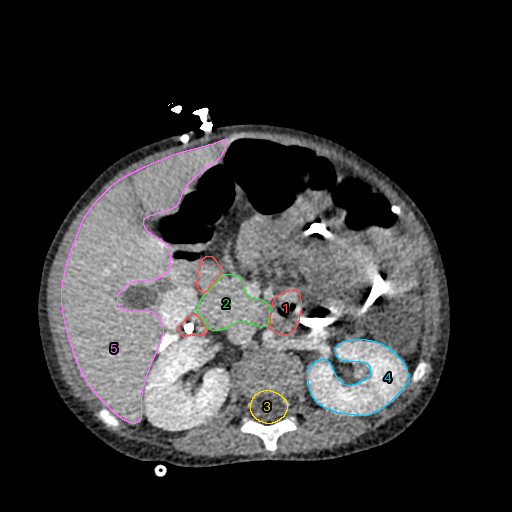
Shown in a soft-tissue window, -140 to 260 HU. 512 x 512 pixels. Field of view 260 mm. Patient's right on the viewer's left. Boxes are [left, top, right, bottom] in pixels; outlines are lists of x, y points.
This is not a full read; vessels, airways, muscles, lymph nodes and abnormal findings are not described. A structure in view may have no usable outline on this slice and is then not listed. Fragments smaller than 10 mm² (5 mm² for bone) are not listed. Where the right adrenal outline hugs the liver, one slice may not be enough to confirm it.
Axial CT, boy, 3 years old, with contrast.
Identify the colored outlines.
1: duodenum
2: pancreas
3: spinal canal
4: left kidney
5: liver
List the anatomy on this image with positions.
Liver at outline 226,138 221,156 186,186 175,207 143,220 146,229 168,246 170,266 156,279 133,281 117,296 117,303 124,310 152,311 163,325 163,334 142,389 141,418 135,423 128,422 114,413 92,390 72,351 61,306 61,287 68,255 88,210 119,179 170,155. Gallbladder: outline 136,281 153,282 156,285 160,296 159,301 154,308 142,310 128,310 123,308 119,304 118,297 120,293 130,284. Right kidney at outline 190,336 209,337 213,340 213,346 205,361 184,375 183,386 195,387 208,368 217,366 223,368 229,376 227,393 218,410 203,423 186,430 164,429 152,423 144,413 146,379 153,363 167,347. Large intestine: outline 246,134 299,142 333,156 382,190 392,203 391,209 399,215 397,224 392,228 370,225 360,232 351,231 339,220 331,199 317,190 306,191 285,211 262,215 240,190 234,205 217,228 214,241 199,260 194,279 199,293 195,310 177,325 180,336 159,351 165,327 155,311 161,299 156,281 170,270 171,251 170,246 151,232 144,221 175,209 186,188 222,158 229,140; outline 400,293 413,293 423,299 419,341 415,351 407,356 399,354 380,341 367,337 363,326 364,318 373,307 387,297. The duodenum is at outline 191,314 196,314 201,319 206,328 206,333 202,335 191,334 186,336 182,336 179,333 179,325; outline 205,256 212,256 216,260 221,269 221,273 210,287 202,293 196,286 196,279 200,262 202,258; outline 292,289 296,290 299,293 301,299 301,310 299,320 296,327 291,333 286,335 280,334 273,331 269,325 272,302 274,298 280,293. The pancreas is at outline 223,274 240,277 250,298 260,299 269,304 269,322 267,325 258,326 238,321 220,330 211,330 206,326 196,308 201,297. Small intestine at outline 307,192 325,195 337,220 349,232 362,233 370,227 393,230 401,220 419,247 420,292 391,293 373,305 362,321 364,337 318,339 296,334 302,314 303,278 299,272 290,267 272,267 243,274 238,268 235,248 244,221 254,213 265,217 287,212. Spinal canal at outline 263,390 270,390 276,392 281,395 287,402 287,410 284,416 272,423 265,423 259,421 252,415 250,411 250,403 252,398 255,394. The left kidney is at outline 354,339 372,340 388,347 404,363 409,377 403,389 387,405 368,415 340,413 323,407 312,397 307,381 309,367 320,359 330,362 337,377 346,385 364,380 370,373 370,367 359,361 341,360 334,350 339,343. The skeleton is at [100, 410, 117, 425]; outline 292,418 293,419 291,420 296,428 282,433 277,438 275,442 276,447 273,450 267,449 263,439 258,435 249,432 244,432 241,430 242,426 245,423 245,420 251,420 264,426 270,426 285,419; [414, 363, 425, 380]. Outer skin contour: outline 202,120 225,126 288,127 335,141 387,175 427,220 439,247 449,291 447,354 438,385 428,404 405,430 389,441 331,459 159,468 125,455 101,441 79,422 59,396 48,371 38,324 42,269 56,232 78,198 109,166 134,150 187,131.